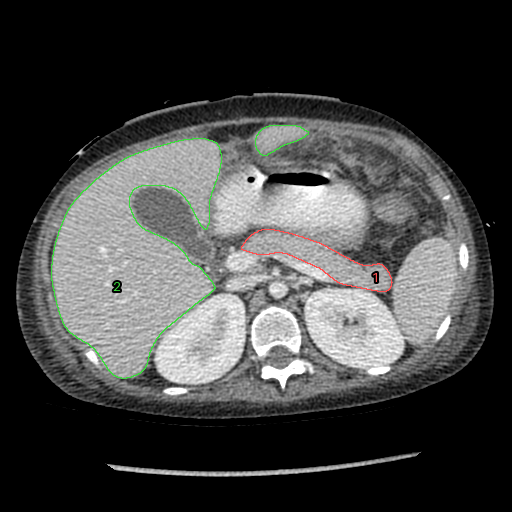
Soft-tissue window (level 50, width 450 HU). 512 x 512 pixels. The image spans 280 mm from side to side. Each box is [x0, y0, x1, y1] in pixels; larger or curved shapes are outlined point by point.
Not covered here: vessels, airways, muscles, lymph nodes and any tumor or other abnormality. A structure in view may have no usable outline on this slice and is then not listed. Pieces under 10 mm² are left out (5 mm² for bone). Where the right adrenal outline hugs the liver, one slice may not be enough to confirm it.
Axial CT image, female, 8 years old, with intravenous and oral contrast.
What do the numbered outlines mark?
1: pancreas
2: liver
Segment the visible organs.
- Liver: outline 192,138 216,142 221,153 219,173 209,200 207,228 200,225 185,198 164,185 135,188 129,197 129,206 143,228 177,245 193,264 203,270 215,288 159,335 140,373 126,378 117,377 107,369 95,350 70,333 62,322 51,280 52,255 58,231 73,201 113,165 143,150; [255, 125, 308, 155]
- Gallbladder: outline 146,187 170,190 183,200 202,237 215,250 215,258 212,262 203,264 194,261 173,239 144,225 139,220 134,211 132,200 138,190
- Right kidney: outline 220,293 238,296 245,308 243,349 239,359 223,375 206,383 181,384 168,380 154,361 159,342 188,314
- Stomach: outline 243,165 318,170 354,185 361,192 368,210 368,223 362,240 355,248 342,250 306,235 268,226 254,226 235,235 217,236 212,228 214,195 225,174
- Pancreas: outline 261,229 274,229 308,238 363,265 382,264 389,272 391,286 386,291 377,291 346,285 337,282 318,267 286,253 256,254 241,249 245,240
- Vertebral canal: [266, 345, 291, 367]
- Left kidney: outline 322,289 358,289 377,296 388,310 403,341 400,355 383,365 356,368 325,354 310,335 304,318 307,299
- Spleen: outline 430,238 444,239 451,244 457,280 439,325 426,341 416,344 408,340 402,332 394,310 393,290 408,255 418,244
- Bone: [86, 350, 97, 363]; [164, 388, 186, 394]; [251, 306, 300, 356]; outline 294,360 299,360 303,364 304,370 301,373 290,374 287,377 283,387 281,386 279,380 274,377 262,377 262,369 265,366 269,365 277,369 283,369; [368, 366, 389, 374]; [436, 316, 450, 338]; [459, 244, 468, 268]
- Body surface (skin): outline 263,92 328,96 381,112 417,135 454,171 479,213 491,261 493,309 487,334 477,353 452,376 415,393 366,406 300,415 182,419 103,407 68,395 47,377 32,356 21,331 16,306 16,278 21,251 43,201 88,143 137,116 188,102